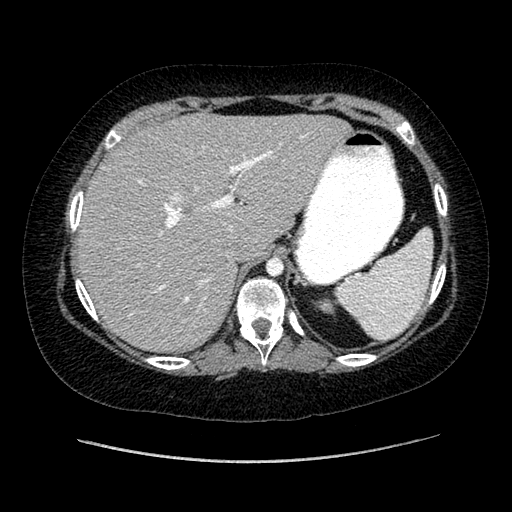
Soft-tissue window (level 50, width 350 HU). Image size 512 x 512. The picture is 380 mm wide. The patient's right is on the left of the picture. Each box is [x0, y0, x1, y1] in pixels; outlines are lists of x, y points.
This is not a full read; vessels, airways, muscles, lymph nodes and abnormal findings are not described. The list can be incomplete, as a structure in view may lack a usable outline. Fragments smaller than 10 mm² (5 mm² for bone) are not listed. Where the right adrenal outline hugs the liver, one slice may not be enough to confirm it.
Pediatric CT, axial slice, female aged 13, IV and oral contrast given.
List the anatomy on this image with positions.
| Label | Position |
|---|---|
| Spinal canal | [252, 317, 271, 333] |
| Liver | outline 191,113 230,116 323,114 342,119 350,128 326,155 299,215 289,229 266,249 237,265 231,299 216,331 193,349 158,352 123,339 96,309 79,265 79,225 91,179 105,156 138,130 |
| Spleen | outline 426,226 432,233 432,254 421,305 399,333 388,339 376,339 340,303 335,289 341,282 368,272 377,261 402,248 |
| Stomach | outline 354,132 371,133 388,146 402,193 403,213 385,246 372,259 334,282 312,283 298,267 296,240 328,159 342,140 |
| Left adrenal gland | [294, 272, 307, 284] |
| Left kidney | [320, 300, 333, 313] |
| Bones | [69, 192, 83, 229]; outline 78,280 83,285 89,296 95,310 95,315 97,317 96,319 88,312 79,298 76,289 76,284; [105, 131, 120, 146]; [147, 357, 188, 369]; [238, 279, 284, 363]; [290, 312, 302, 333]; [338, 354, 375, 366]; outline 404,122 406,122 409,127 413,130 414,134 411,143 408,142 396,129; outline 441,266 443,266 445,269 443,282 437,295 430,302 432,286 436,274; [434, 185, 446, 215] |
| Skin surface | outline 314,62 365,66 400,81 431,109 461,153 481,200 489,251 485,303 465,348 448,368 420,387 354,409 291,421 234,423 142,410 126,411 101,405 73,390 51,369 36,343 26,309 22,279 22,252 30,205 46,168 70,131 111,89 155,68 180,64 275,66 |